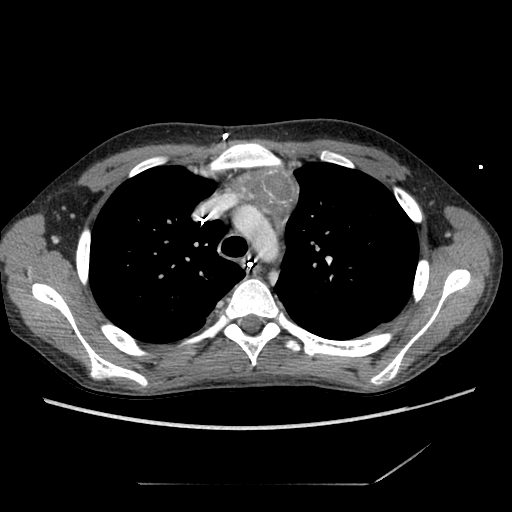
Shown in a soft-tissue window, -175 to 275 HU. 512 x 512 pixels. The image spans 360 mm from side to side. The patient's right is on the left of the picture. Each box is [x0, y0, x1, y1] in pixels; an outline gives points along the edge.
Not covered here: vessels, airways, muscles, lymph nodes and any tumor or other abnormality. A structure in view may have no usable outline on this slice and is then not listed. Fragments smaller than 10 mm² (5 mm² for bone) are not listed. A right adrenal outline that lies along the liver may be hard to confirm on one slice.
Axial CT, 14 y, male, with intravenous and oral contrast.
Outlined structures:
The right lung is at outline 158,166 180,166 214,184 212,192 194,205 189,217 200,227 213,220 221,221 225,231 216,243 216,254 226,264 236,264 244,272 216,301 198,329 164,343 143,341 118,326 102,310 90,285 92,231 100,211 119,186. The thymus is at outline 270,167 280,167 290,171 296,180 298,188 297,200 281,227 274,226 266,214 244,192 223,189 228,181 240,174. The spinal canal is at [241, 314, 261, 332]. Esophagus: [241, 254, 261, 274]. Left lung: outline 312,162 358,170 376,180 391,193 417,235 417,262 405,304 389,320 346,339 323,337 299,325 275,289 286,253 286,225 300,199 300,184 295,172 with a hole 311,239 320,246 318,252 309,244 with a hole 327,253 334,258 329,267 323,259. The bones are at outline 35,283 48,285 61,296 74,319 79,333 96,354 114,365 131,370 141,375 145,379 146,384 143,385 134,379 125,376 93,376 91,374 92,366 89,354 68,319 56,307 51,304 41,302 33,296 32,286; [76, 231, 89, 282]; outline 109,324 120,329 130,336 137,347 143,353 141,355 133,355 126,353 116,347 105,336 102,331 102,327; outline 152,158 161,158 163,159 163,161 161,163 147,167 133,175 130,175 130,172 138,164; outline 247,280 258,280 267,288 278,310 277,314 274,317 267,317 248,313 243,316 231,319 229,318 213,335 203,337 197,341 187,342 212,327 223,315 226,318 228,316 226,309 234,292; [211, 143, 280, 170]; outline 270,322 276,324 279,328 279,331 275,336 269,339 263,345 256,356 256,363 254,365 252,364 247,353 241,346 237,342 229,338 224,332 227,326 230,324 235,324 244,335 249,337 257,337 262,333 265,326; outline 280,314 299,328 327,340 361,340 381,334 389,334 390,337 383,346 363,356 340,356 322,353 314,353 310,355 304,350 305,345 303,341 280,323 278,319; [287, 341, 299, 350]; outline 323,152 341,156 348,160 353,166 347,166 333,161 329,161 324,158 323,159 321,157; outline 456,269 464,269 469,272 470,280 468,283 461,289 456,290 446,296 432,322 405,351 397,371 392,378 379,385 376,385 371,379 386,368 410,340 429,321 442,296 443,286 446,278; outline 394,186 400,188 415,202 421,214 421,219 419,221 413,220 402,207 394,192; [413, 260, 429, 300]. The skin surface is at outline 310,118 360,124 396,141 459,193 497,234 502,252 501,274 487,313 461,345 418,378 379,395 355,395 312,386 200,389 152,396 115,395 80,386 14,332 1,294 1,230 53,180 91,150 122,132 148,124 189,122 234,126.